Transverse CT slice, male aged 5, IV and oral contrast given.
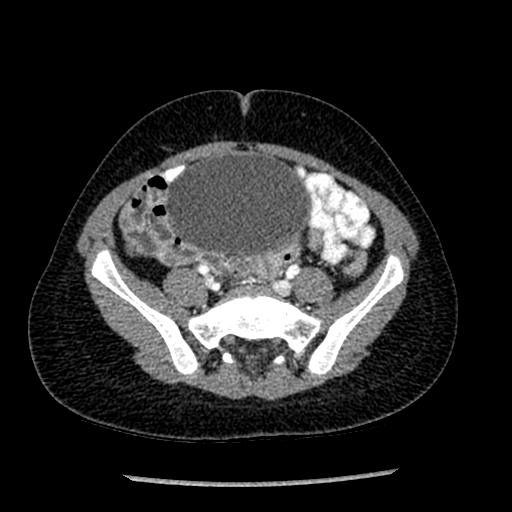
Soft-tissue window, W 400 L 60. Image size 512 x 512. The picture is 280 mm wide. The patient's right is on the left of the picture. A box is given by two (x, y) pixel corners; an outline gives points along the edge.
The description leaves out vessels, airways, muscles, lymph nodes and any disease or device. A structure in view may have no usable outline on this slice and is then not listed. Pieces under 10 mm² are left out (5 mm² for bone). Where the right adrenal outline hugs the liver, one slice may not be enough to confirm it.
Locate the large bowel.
Outline (297, 241) (301, 245) (299, 248) (301, 252) (300, 256) (295, 261) (275, 273) (269, 275) (237, 276) (232, 274) (231, 272) (232, 263) (241, 257) (247, 256) (258, 258) (268, 256) (283, 250); (308, 228)-(322, 250); (342, 250)-(366, 276); area 6.0 cm².
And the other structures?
Small bowel: outline (177, 165) (182, 167) (167, 182) (163, 196) (167, 223) (174, 236) (190, 251) (220, 257) (223, 262) (222, 273) (214, 272) (202, 262) (166, 265) (152, 256) (136, 255) (127, 250) (120, 229) (120, 215) (124, 206) (144, 181); outline (301, 167) (329, 174) (343, 188) (350, 190) (364, 201) (370, 213) (368, 222) (374, 230) (372, 241) (367, 248) (356, 245) (351, 248) (351, 254) (347, 258) (334, 264) (322, 258) (324, 233) (320, 227) (309, 223) (313, 200) (310, 188) (299, 169); area 25.3 cm²
Bladder: outline (227, 152) (251, 152) (271, 157) (291, 168) (304, 183) (310, 199) (307, 222) (285, 247) (262, 255) (203, 252) (186, 245) (172, 229) (166, 198) (173, 179) (195, 162); area 36.5 cm²
Bone: outline (104, 250) (107, 250) (109, 253) (114, 267) (129, 290) (146, 305) (168, 317) (177, 326) (182, 339) (191, 350) (197, 363) (196, 368) (191, 373) (182, 373) (177, 369) (170, 351) (156, 327) (135, 306) (92, 274) (94, 262) (98, 254); outline (245, 296) (252, 299) (267, 296) (287, 302) (302, 313) (319, 320) (319, 329) (298, 355) (288, 342) (279, 336) (247, 338) (228, 333) (219, 339) (215, 347) (208, 348) (189, 329) (188, 324) (192, 318); (223, 352)-(232, 363); (276, 357)-(282, 361); outline (390, 256) (394, 256) (399, 260) (403, 274) (402, 279) (378, 299) (350, 330) (342, 342) (330, 368) (320, 374) (312, 372) (309, 368) (310, 359) (326, 337) (330, 326) (359, 305) (368, 296) (382, 276)
Body surface (skin): outline (265, 89) (307, 94) (350, 115) (382, 146) (413, 190) (435, 228) (457, 295) (457, 331) (443, 371) (432, 386) (405, 409) (373, 423) (318, 437) (169, 441) (123, 433) (80, 418) (47, 391) (34, 367) (28, 342) (31, 299) (72, 206) (111, 147) (150, 111) (195, 92)